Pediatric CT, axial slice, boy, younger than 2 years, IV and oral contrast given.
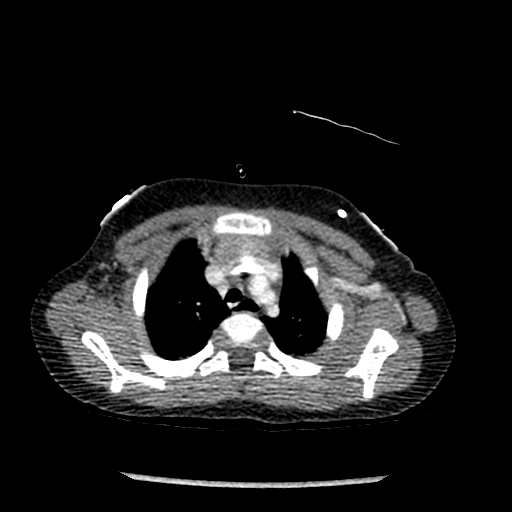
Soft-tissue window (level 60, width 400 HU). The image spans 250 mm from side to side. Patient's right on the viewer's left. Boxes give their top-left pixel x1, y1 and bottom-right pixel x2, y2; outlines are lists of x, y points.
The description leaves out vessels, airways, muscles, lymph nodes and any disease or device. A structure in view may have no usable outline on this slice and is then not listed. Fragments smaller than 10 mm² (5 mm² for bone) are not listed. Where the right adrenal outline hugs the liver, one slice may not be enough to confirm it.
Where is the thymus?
At x1=211 y1=234 x2=279 y2=261.
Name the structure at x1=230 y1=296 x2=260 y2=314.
Esophagus.
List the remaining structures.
Vertebral canal: x1=228 y1=345 x2=254 y2=372
Right lung: outline [186, 242, 194, 244, 203, 263, 203, 278, 218, 296, 224, 300, 231, 290, 237, 290, 240, 296, 234, 301, 225, 302, 227, 312, 213, 327, 199, 350, 171, 359, 161, 355, 154, 346, 146, 323, 146, 302, 149, 291, 175, 250]
Left lung: outline [291, 253, 299, 259, 327, 318, 321, 344, 311, 353, 304, 355, 283, 352, 262, 320, 265, 316, 275, 317, 279, 313, 283, 260]
Bone: outline [87, 331, 96, 333, 103, 339, 109, 348, 112, 357, 118, 365, 131, 372, 137, 372, 141, 375, 153, 378, 160, 378, 164, 381, 165, 387, 163, 389, 160, 389, 145, 385, 140, 381, 128, 380, 122, 384, 122, 387, 119, 391, 112, 391, 110, 388, 112, 381, 112, 373, 110, 369, 86, 346, 81, 339, 83, 334]; x1=133 y1=270 x2=147 y2=315; outline [210, 341, 213, 346, 212, 353, 204, 358, 201, 363, 203, 364, 211, 360, 218, 352, 224, 351, 227, 354, 227, 371, 219, 369, 206, 375, 201, 375, 200, 363, 194, 369, 194, 372, 191, 375, 185, 377, 165, 377, 149, 370, 150, 368, 141, 357, 141, 355, 145, 352, 164, 360, 183, 360, 197, 354]; x1=214 y1=213 x2=270 y2=234; x1=222 y1=314 x2=261 y2=344; outline [272, 342, 277, 349, 283, 354, 298, 360, 303, 360, 320, 366, 320, 370, 313, 375, 305, 376, 291, 375, 287, 371, 283, 370, 277, 377, 274, 377, 274, 373, 264, 369, 255, 370, 255, 355, 258, 352, 262, 352, 274, 362, 279, 362, 269, 351, 270, 344]; x1=306 y1=267 x2=317 y2=283; x1=327 y1=304 x2=343 y2=339; outline [377, 328, 385, 330, 396, 341, 398, 347, 382, 362, 380, 371, 377, 374, 374, 382, 372, 396, 366, 398, 363, 395, 363, 379, 359, 376, 347, 376, 345, 374, 349, 369, 353, 368, 358, 363, 366, 345, 373, 335, 374, 330]
Body surface (skin): outline [172, 178, 307, 184, 327, 188, 349, 200, 433, 282, 445, 302, 453, 323, 455, 343, 451, 361, 435, 388, 421, 402, 396, 415, 295, 424, 120, 415, 84, 403, 67, 393, 44, 365, 34, 342, 31, 329, 34, 301, 54, 275, 87, 249, 106, 214, 124, 195, 138, 187]